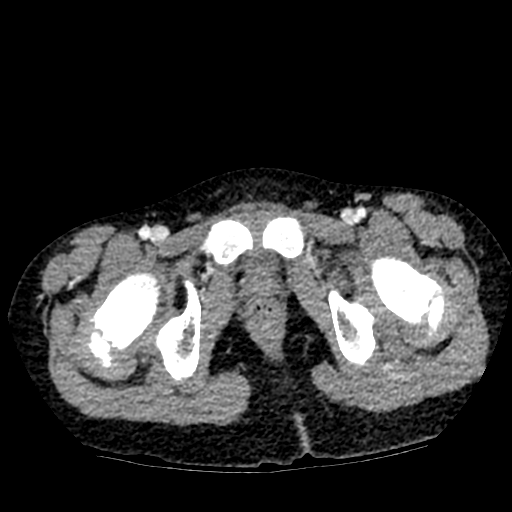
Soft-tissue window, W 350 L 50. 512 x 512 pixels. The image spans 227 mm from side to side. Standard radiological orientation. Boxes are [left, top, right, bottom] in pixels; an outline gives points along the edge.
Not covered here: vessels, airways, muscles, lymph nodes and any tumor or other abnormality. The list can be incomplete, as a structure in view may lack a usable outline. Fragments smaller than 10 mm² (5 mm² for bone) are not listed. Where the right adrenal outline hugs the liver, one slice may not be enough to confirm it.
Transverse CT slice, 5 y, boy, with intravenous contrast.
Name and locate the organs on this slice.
Right proximal femur: outline 136,271 150,272 157,277 161,290 160,300 148,325 117,355 111,367 105,367 88,348 90,325 94,314 111,289 124,277; about 8.5 cm² on this slice. Urinary bladder: outline 254,249 271,249 277,252 281,258 281,264 279,268 272,272 250,272 243,269 239,265 239,259 246,252; about 1.7 cm² on this slice. The prostate is at outline 247,274 277,275 283,285 283,290 275,295 252,295 245,293 240,289 239,282 241,277; about 1.7 cm² on this slice. The rectum is at outline 274,296 279,300 282,309 281,328 279,334 275,338 271,340 265,340 260,338 250,326 245,313 245,305 246,302 252,297 269,298; about 2.7 cm² on this slice. The left proximal femur is at outline 382,254 390,254 403,260 443,289 447,298 447,308 443,319 435,329 430,331 421,324 403,319 383,304 374,287 371,273 372,257; about 7.3 cm² on this slice. The other bones are at outline 188,283 193,286 200,307 199,356 193,372 186,377 177,379 167,370 156,339 162,327 185,310 188,302; outline 224,220 238,222 244,226 251,235 251,246 242,251 228,263 218,262 214,256 205,248 206,240 213,226; outline 277,218 291,218 297,223 299,227 303,243 300,252 293,257 287,257 273,248 266,247 262,242 262,237 266,227 271,221; outline 332,292 336,292 349,303 361,305 373,318 371,328 375,343 371,354 362,363 355,363 349,360 339,347 328,300. Outer skin contour: outline 252,167 280,168 337,182 398,186 441,194 470,210 510,256 510,302 489,358 459,409 433,436 413,445 360,457 305,459 241,468 204,467 97,449 75,435 47,402 26,367 10,322 15,288 36,254 76,226 156,202 219,174.